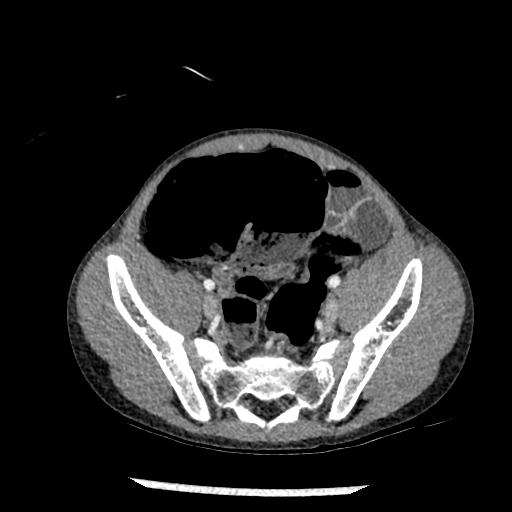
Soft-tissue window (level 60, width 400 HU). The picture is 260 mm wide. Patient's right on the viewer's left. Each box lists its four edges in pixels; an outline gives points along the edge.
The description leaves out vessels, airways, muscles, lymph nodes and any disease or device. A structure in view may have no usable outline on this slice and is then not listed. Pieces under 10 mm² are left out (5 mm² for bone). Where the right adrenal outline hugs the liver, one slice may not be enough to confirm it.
Axial CT, 8 y, male, IV contrast given.
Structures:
| Structure | Location |
|---|---|
| Small intestine | outline (328, 168) (343, 168) (354, 172) (390, 213) (389, 235) (380, 246) (365, 255) (339, 257) (332, 252) (330, 244) (326, 241) (306, 251) (328, 223) (331, 196) (331, 184) (326, 171); 11.8 cm² |
| Large intestine | outline (273, 146) (304, 154) (320, 165) (329, 184) (326, 220) (302, 255) (286, 263) (295, 264) (295, 268) (269, 280) (269, 289) (259, 309) (257, 342) (241, 351) (229, 342) (224, 332) (220, 296) (212, 277) (215, 268) (226, 269) (214, 264) (192, 268) (162, 261) (143, 243) (142, 219) (154, 190) (178, 161) (197, 155); outline (322, 244) (327, 244) (329, 251) (346, 266) (341, 273) (332, 275) (328, 280) (327, 296) (320, 308) (313, 337) (302, 349) (293, 350) (283, 339) (264, 335) (262, 326) (266, 307) (278, 286) (289, 280) (301, 280) (304, 277) (306, 260) (312, 251); 69.7 cm² |
| Bones | outline (111, 254) (123, 260) (135, 290) (150, 312) (164, 325) (183, 336) (182, 345) (188, 363) (207, 407) (207, 420) (197, 419) (187, 411) (152, 351) (115, 306) (107, 265) (107, 257); outline (196, 338) (204, 339) (214, 343) (219, 350) (219, 354) (222, 360) (228, 367) (231, 368) (241, 366) (247, 360) (257, 357) (284, 358) (295, 366) (309, 368) (314, 362) (313, 358) (318, 349) (328, 342) (337, 340) (339, 342) (332, 356) (330, 358) (323, 360) (327, 362) (332, 368) (331, 370) (332, 376) (334, 379) (333, 383) (320, 403) (314, 407) (306, 406) (301, 407) (298, 411) (297, 418) (291, 422) (280, 422) (271, 427) (269, 427) (266, 424) (262, 427) (256, 423) (245, 422) (239, 418) (232, 407) (229, 406) (225, 407) (224, 405) (233, 401) (236, 398) (237, 406) (243, 407) (262, 420) (267, 425) (290, 408) (296, 406) (298, 404) (298, 398) (305, 401) (311, 406) (316, 404) (320, 400) (321, 395) (328, 386) (330, 378) (329, 377) (327, 380) (324, 379) (319, 381) (314, 369) (312, 370) (302, 369) (288, 374) (284, 373) (283, 375) (289, 383) (289, 387) (293, 393) (292, 394) (284, 393) (275, 398) (263, 399) (250, 392) (244, 392) (239, 396) (238, 395) (247, 384) (251, 383) (240, 371) (232, 372) (227, 369) (222, 369) (214, 373) (215, 377) (206, 371) (204, 373) (212, 384) (215, 391) (215, 396) (217, 401) (221, 404) (220, 405) (215, 400) (214, 394) (209, 384) (202, 378) (201, 371) (203, 367) (210, 361) (198, 355) (197, 348) (194, 343) (194, 340); outline (413, 259) (418, 259) (421, 263) (421, 289) (415, 313) (386, 348) (350, 410) (339, 419) (328, 419) (354, 347) (354, 336) (383, 308) (406, 266) |
| Skin surface | outline (242, 128) (294, 132) (342, 152) (382, 184) (458, 259) (473, 300) (470, 346) (452, 385) (417, 417) (368, 437) (337, 445) (288, 451) (221, 451) (187, 443) (127, 419) (102, 401) (85, 379) (74, 357) (67, 327) (68, 292) (83, 257) (160, 167) (204, 137) |